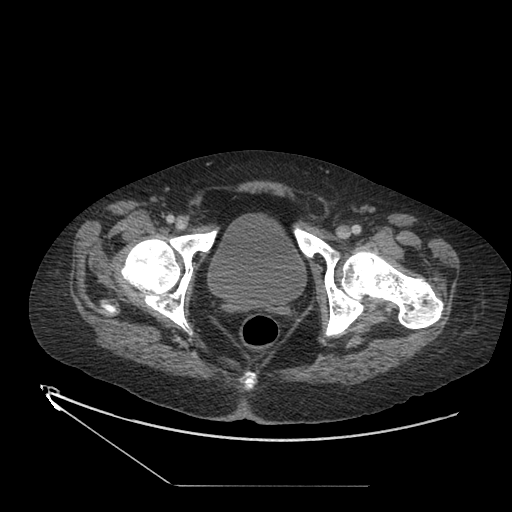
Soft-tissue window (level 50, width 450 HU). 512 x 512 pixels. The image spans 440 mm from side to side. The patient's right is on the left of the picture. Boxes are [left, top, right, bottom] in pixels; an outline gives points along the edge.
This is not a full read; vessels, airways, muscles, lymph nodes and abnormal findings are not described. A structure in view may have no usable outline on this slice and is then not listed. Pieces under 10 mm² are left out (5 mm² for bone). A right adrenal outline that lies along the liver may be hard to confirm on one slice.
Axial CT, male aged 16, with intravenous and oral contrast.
On this slice:
[{"structure": "urinary bladder", "location": ["outline 250,213 274,220 303,262 306,283 302,292 291,301 273,305 239,303 215,295 208,286 208,270 226,232 237,218"]},
{"structure": "rectum", "location": ["outline 257,313 264,313 270,315 276,320 279,326 279,334 275,342 271,346 260,350 251,349 244,346 240,338 240,327 244,320 251,314"]},
{"structure": "right femoral head", "location": ["outline 103,299 111,300 114,302 118,306 118,310 115,313 107,313 103,311 100,308 100,302", "outline 152,238 162,240 172,249 179,266 179,276 176,282 167,289 159,292 145,292 133,285 122,275 122,267 129,252 140,242"]},
{"structure": "left proximal femur", "location": ["outline 358,252 375,254 402,273 423,278 443,305 439,318 424,327 411,329 400,322 398,319 400,308 391,301 373,295 361,299 351,296 342,285 343,267 346,261"]},
{"structure": "other bones", "location": ["outline 213,230 215,230 216,233 211,247 206,252 196,251 191,258 193,269 184,296 183,306 184,317 191,331 190,334 168,317 149,307 144,301 145,297 141,295 144,292 159,293 164,291 168,294 172,294 178,288 185,273 185,264 182,255 169,245 170,238 193,233 206,233", "[245, 372, 255, 387]", "outline 296,228 315,235 338,254 338,259 333,269 333,282 338,289 344,290 363,306 362,312 341,334 328,336 325,332 330,312 324,286 324,277 327,269 326,260 319,252 308,257 300,249 294,233"]},
{"structure": "outer skin contour", "location": ["outline 236,150 287,152 335,164 439,210 485,239 510,269 509,295 499,333 487,361 433,391 377,413 335,423 274,426 246,420 222,422 191,417 150,403 50,356 32,331 28,298 44,255 66,225 100,198 140,178 186,160"]}]